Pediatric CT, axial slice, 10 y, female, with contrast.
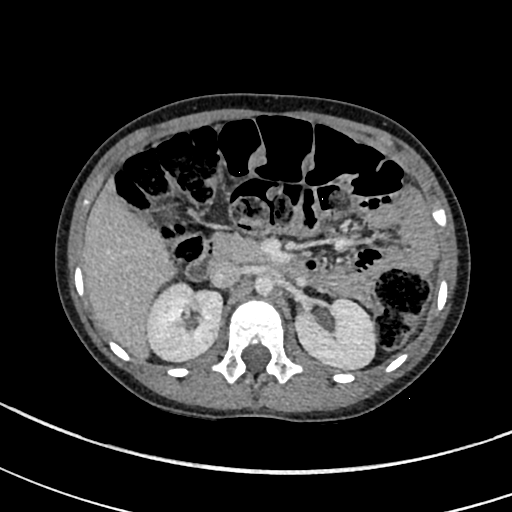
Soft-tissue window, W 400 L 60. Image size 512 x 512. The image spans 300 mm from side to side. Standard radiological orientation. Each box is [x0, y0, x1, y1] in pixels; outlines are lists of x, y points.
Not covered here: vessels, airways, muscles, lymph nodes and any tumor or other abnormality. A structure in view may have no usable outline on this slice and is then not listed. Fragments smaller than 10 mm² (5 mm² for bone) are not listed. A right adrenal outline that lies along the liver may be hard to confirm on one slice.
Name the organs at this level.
Liver, large intestine, right kidney, gallbladder, duodenum, pancreas, spinal canal, left kidney and small intestine.
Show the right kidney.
Outline 177,282 186,283 196,292 202,289 219,292 222,297 222,310 215,342 192,359 173,362 162,359 151,349 146,334 146,319 156,296; 16.6 cm².
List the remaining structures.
Liver: outline 110,174 113,175 116,200 158,235 174,273 156,290 149,302 143,325 149,348 145,359 132,355 103,329 85,292 82,265 84,233 92,206; 33.3 cm²
Large intestine: outline 274,113 326,124 386,153 405,169 403,186 393,193 358,197 352,213 332,221 314,238 278,233 254,236 236,229 229,221 225,207 226,196 233,183 228,178 220,183 211,203 203,207 188,204 171,194 156,198 152,203 153,216 160,224 183,221 191,231 203,232 203,251 184,265 183,278 176,279 170,252 162,236 133,215 117,198 114,174 118,166 135,150 164,136 213,122; outline 391,266 418,272 431,282 433,290 417,327 403,346 394,351 383,351 378,345 373,322 375,303 372,286 378,274; 101.0 cm²
Gallbladder: [155, 203, 176, 222]; 1.2 cm²
Duodenum: outline 208,238 211,238 213,240 212,250 219,260 211,268 207,277 203,281 190,281 185,275 185,268 190,262 198,259 203,255 206,247 205,242; [268, 255, 320, 278]; 5.5 cm²
Pancreas: [214, 232, 268, 262]; 4.4 cm²
Spinal canal: [242, 344, 270, 371]
Left kidney: outline 338,299 346,299 358,304 368,314 373,326 375,354 367,365 359,369 342,370 318,361 305,350 296,333 294,316 298,310 309,312 325,330 333,332 336,329 336,321 330,312 330,305; 13.8 cm²
Small intestine: outline 407,182 422,194 439,243 439,257 432,274 428,276 400,264 386,265 371,281 372,310 352,298 323,293 310,287 324,264 340,262 363,246 392,244 398,240 392,230 368,227 357,212 357,203 361,198 396,194; 24.8 cm²
Bones: [75, 268, 83, 294]; [110, 342, 129, 360]; [168, 368, 187, 376]; outline 253,300 265,302 277,312 281,322 282,347 285,356 302,369 282,383 267,371 266,367 272,355 262,343 248,344 242,349 240,357 245,369 233,382 229,382 221,372 212,368 222,361 228,350 229,328 234,312 242,304; [333, 374, 354, 383]; [386, 354, 406, 371]; [433, 209, 445, 225]; [437, 282, 447, 309]
Skin surface: outline 234,92 329,98 383,114 403,126 426,148 445,175 461,208 469,241 470,273 463,313 452,336 431,364 408,386 378,407 349,421 309,425 262,417 214,420 163,411 133,394 96,361 79,339 62,307 54,264 56,231 68,192 88,159 117,130 151,110 195,96